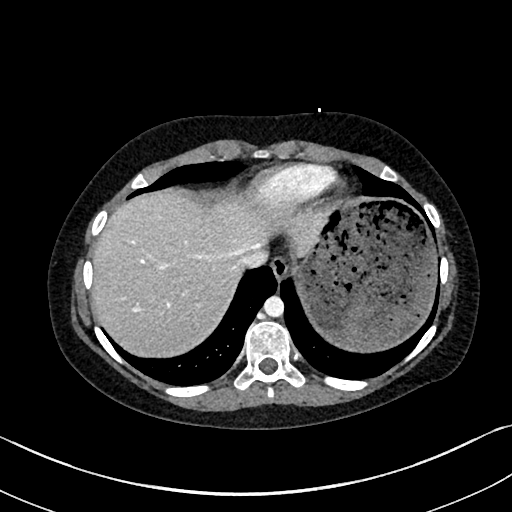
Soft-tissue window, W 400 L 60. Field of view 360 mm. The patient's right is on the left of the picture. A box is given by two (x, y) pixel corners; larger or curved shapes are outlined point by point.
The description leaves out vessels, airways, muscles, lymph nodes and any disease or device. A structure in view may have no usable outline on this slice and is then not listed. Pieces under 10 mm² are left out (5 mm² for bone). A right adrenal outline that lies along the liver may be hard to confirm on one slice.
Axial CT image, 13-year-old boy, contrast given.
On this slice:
[{"structure": "liver", "location": ["outline (170, 187) (202, 203) (218, 202) (239, 192) (252, 212) (266, 221) (289, 218) (325, 198) (341, 202) (322, 218) (302, 257) (296, 255) (287, 234) (280, 233) (271, 239) (267, 245) (267, 260) (241, 273) (223, 314) (201, 341) (174, 355) (136, 355) (122, 347) (98, 318) (92, 296) (94, 249) (106, 224) (122, 204) (142, 194)"]},
{"structure": "right lung", "location": ["outline (264, 265) (271, 268) (277, 289) (263, 303) (247, 329) (235, 361) (218, 378) (196, 385) (166, 384) (131, 366) (117, 351) (115, 345) (136, 356) (152, 358) (172, 357) (187, 352) (201, 343) (217, 326) (244, 272)", "outline (210, 161) (237, 161) (244, 167) (240, 173) (229, 181) (214, 187) (193, 188) (172, 186) (155, 191) (136, 193) (173, 168) (186, 164)"]},
{"structure": "heart", "location": ["outline (296, 162) (327, 164) (338, 170) (343, 179) (329, 193) (292, 215) (280, 219) (260, 217) (245, 200) (242, 188) (266, 169)"]},
{"structure": "spinal canal", "location": ["(259, 358)-(277, 374)"]},
{"structure": "esophagus", "location": ["(271, 256)-(287, 277)"]},
{"structure": "left lung", "location": ["outline (287, 281) (291, 282) (303, 315) (313, 331) (330, 346) (350, 354) (386, 352) (409, 340) (428, 321) (429, 323) (413, 348) (378, 375) (353, 379) (330, 375) (315, 367) (302, 354) (292, 338) (284, 317) (284, 300) (280, 295) (280, 286)", "outline (358, 169) (364, 170) (380, 180) (396, 184) (412, 198) (413, 203) (407, 201) (403, 197) (396, 197) (394, 195) (364, 194) (362, 190) (364, 185) (357, 173)"]},
{"structure": "stomach", "location": ["outline (372, 196) (398, 198) (421, 215) (433, 244) (435, 288) (424, 321) (411, 335) (388, 349) (365, 352) (340, 345) (317, 330) (308, 313) (297, 274) (325, 217) (341, 204)"]},
{"structure": "bones", "location": ["(83, 262)-(92, 287)", "(92, 211)-(106, 234)", "outline (97, 327) (110, 343) (121, 361) (118, 361) (111, 356) (101, 344) (95, 332) (95, 328)", "(132, 174)-(147, 187)", "(166, 386)-(207, 397)", "outline (261, 322) (273, 322) (286, 330) (289, 342) (287, 357) (289, 363) (304, 379) (300, 386) (296, 387) (283, 378) (269, 382) (257, 379) (244, 389) (240, 389) (234, 384) (248, 365) (245, 347) (247, 333) (252, 325) with a hole (265, 357) (272, 357) (278, 363) (278, 368) (270, 375) (264, 374) (258, 368) (258, 364)", "(254, 150)-(269, 157)", "(268, 388)-(273, 397)", "(294, 349)-(299, 359)", "(325, 377)-(365, 390)", "(380, 167)-(396, 180)", "outline (432, 326) (435, 327) (435, 331) (430, 340) (416, 354) (408, 359) (407, 358) (415, 349) (422, 337)", "outline (426, 204) (432, 206) (438, 215) (439, 225) (437, 227) (432, 223) (426, 213) (424, 208)", "(440, 258)-(448, 282)"]},
{"structure": "skin surface", "location": ["outline (304, 112) (355, 114) (387, 126) (425, 157) (451, 191) (467, 223) (479, 272) (475, 326) (458, 366) (445, 377) (373, 409) (333, 421) (285, 429) (223, 429) (168, 421) (127, 407) (91, 385) (62, 353) (52, 327) (48, 303) (48, 269) (56, 239) (68, 213) (91, 179) (127, 142) (165, 122) (192, 116) (279, 116)"]}]